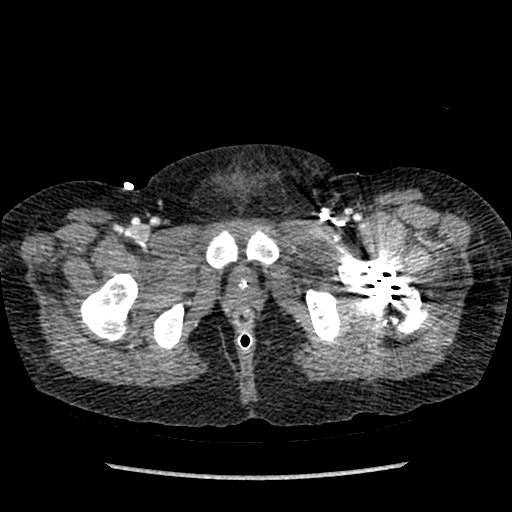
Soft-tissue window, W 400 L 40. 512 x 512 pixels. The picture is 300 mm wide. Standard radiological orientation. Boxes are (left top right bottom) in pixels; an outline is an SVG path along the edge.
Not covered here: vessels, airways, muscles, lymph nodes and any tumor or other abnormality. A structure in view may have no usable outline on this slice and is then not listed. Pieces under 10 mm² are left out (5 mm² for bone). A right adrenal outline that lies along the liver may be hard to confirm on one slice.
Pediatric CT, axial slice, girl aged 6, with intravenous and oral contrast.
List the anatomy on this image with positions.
Bladder: (227 266 259 301). The upper right femur is at outline M121 273L128 275L134 280L138 288L137 295L127 311L123 323L125 329L123 334L115 340H107L95 334L87 326L82 316V305L91 294L99 290L110 278Z. Upper left femur: outline M346 259L383 260L402 274L407 282L418 290L421 300L429 306L428 313L417 330L409 335H396L392 329L388 309L371 310L364 303L368 299L366 295L348 290L343 284L340 272L341 265Z. Remaining bones at (154 304 183 348); (206 232 237 267); (246 232 277 263); (306 291 339 341). Body surface (skin): outline M239 144H276L298 148L319 156L338 170L356 174L395 167L426 168L463 182L491 205L510 226V299L491 355L472 387L445 401L401 415L366 413L320 425L281 426L250 420L219 427H174L123 421L83 411L55 399L36 385L20 355L1 298V218L25 198L55 184L92 180L136 191L162 168L180 158Z.